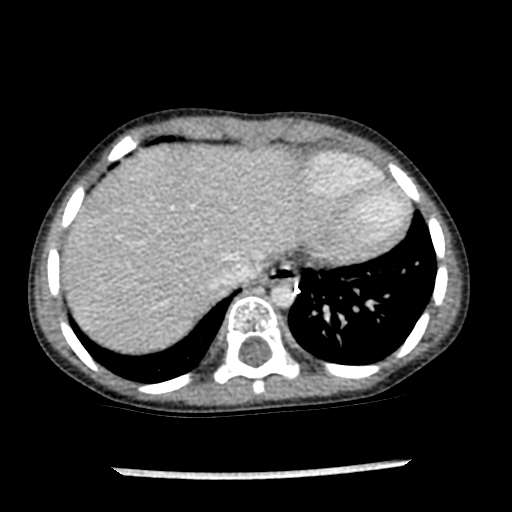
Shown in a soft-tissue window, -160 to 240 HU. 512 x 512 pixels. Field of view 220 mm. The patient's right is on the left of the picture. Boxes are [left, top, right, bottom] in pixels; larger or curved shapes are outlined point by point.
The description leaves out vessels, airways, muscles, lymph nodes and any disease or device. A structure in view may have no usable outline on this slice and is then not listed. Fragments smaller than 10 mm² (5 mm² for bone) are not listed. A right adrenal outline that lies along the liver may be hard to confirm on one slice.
CT, axial slice, male aged 4, with intravenous and oral contrast.
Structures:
The liver is at outline 168,144 244,148 278,144 298,149 303,155 303,179 331,207 332,216 321,235 322,260 303,250 282,252 249,280 216,299 175,340 150,351 120,351 91,337 73,315 63,279 66,244 85,200 109,172 140,152. The right lung is at outline 220,302 226,304 225,312 203,356 188,371 163,381 142,382 113,372 89,352 76,331 77,329 96,345 115,354 130,357 155,354 183,340. The spinal canal is at outline 251,336 259,336 263,338 267,342 271,350 271,356 258,367 243,362 238,356 242,343. Esophagus at outline 280,261 292,262 297,268 298,272 292,281 277,285 268,285 264,279 264,269. The left lung is at outline 416,214 423,220 431,241 435,276 427,301 402,342 385,356 368,363 330,361 303,347 292,333 288,317 302,292 300,284 305,272 320,280 323,274 364,264 389,253 406,237 with a hole 369,297 382,302 374,313 361,305 with a hole 323,302 328,303 332,311 330,325 319,316 308,316 315,306 with a hole 337,310 342,311 348,320 343,329 339,328. The heart is at outline 323,152 339,152 367,159 399,186 410,203 410,214 403,234 394,244 375,255 347,263 334,262 327,257 323,239 334,221 335,208 307,180 303,169 308,160. The bones are at [47, 249, 59, 294]; outline 63,322 70,328 87,352 96,369 94,370 89,367 77,355 67,342 61,328 61,324; [62, 187, 83, 226]; [108, 136, 135, 160]; [140, 375, 188, 393]; outline 250,296 267,302 276,316 276,327 283,349 298,364 298,372 294,377 271,372 261,377 235,375 223,383 216,380 215,374 226,364 229,345 228,323 232,307 238,300 with a hole 251,335 258,335 265,339 272,350 272,356 257,368 244,364 237,357 241,343; [253, 380, 263, 392]; outline 327,364 336,364 344,366 376,366 377,370 364,377 346,378 333,374 327,368; [389, 164, 419, 200]; [398, 314, 428, 356]; [429, 218, 444, 257]; [434, 267, 447, 304]. Skin surface at outline 176,108 332,114 359,122 395,145 432,186 453,220 464,247 469,271 469,300 463,324 453,341 412,375 376,395 340,403 237,415 167,414 141,409 104,397 59,368 38,341 28,307 30,259 45,214 73,171 106,136 135,118.